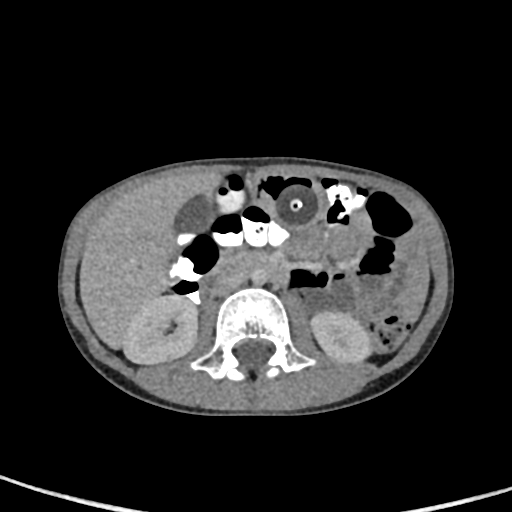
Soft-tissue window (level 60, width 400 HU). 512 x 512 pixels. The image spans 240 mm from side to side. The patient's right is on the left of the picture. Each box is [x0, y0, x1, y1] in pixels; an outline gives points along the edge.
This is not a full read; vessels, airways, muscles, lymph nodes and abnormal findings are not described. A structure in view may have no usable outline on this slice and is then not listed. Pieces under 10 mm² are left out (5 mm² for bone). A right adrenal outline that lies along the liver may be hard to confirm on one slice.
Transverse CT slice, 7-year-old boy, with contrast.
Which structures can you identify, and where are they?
[{"structure": "liver", "location": ["outline 192,172 215,173 221,180 211,190 195,191 177,205 170,223 174,246 167,262 165,285 134,311 125,326 120,345 115,349 94,329 82,302 80,271 88,234 104,209 125,192 158,178"]},
{"structure": "gallbladder", "location": ["[173, 192, 211, 233]"]},
{"structure": "stomach", "location": ["outline 257,172 297,174 314,179 319,185 323,197 319,218 310,226 300,230 292,230 282,225 251,198 250,183 252,176"]},
{"structure": "pancreas", "location": ["[222, 250, 264, 262]"]},
{"structure": "duodenum", "location": ["outline 257,258 269,258 281,263 286,269 286,274 283,280 276,280 263,268 253,269 243,273 227,274 218,282 215,287 213,298 210,300 202,300 202,281 214,269 224,264"]},
{"structure": "small intestine", "location": ["[215, 172, 245, 212]", "outline 374,191 384,191 398,199 423,234 429,277 418,317 414,320 400,309 383,311 362,320 336,310 306,310 285,292 284,284 291,268 315,268 322,262 318,259 292,259 282,252 281,247 294,233 318,223 321,223 321,244 326,247 332,229 349,228 354,213 365,206"]},
{"structure": "large intestine", "location": ["outline 251,204 260,207 281,225 289,233 289,238 277,246 255,247 244,244 225,248 218,263 200,281 198,305 187,297 168,291 168,272 178,251 176,237 180,234 204,232 217,216 240,212", "outline 321,176 338,178 347,184 360,185 370,191 364,205 352,213 347,227 332,227 329,230 328,242 326,245 323,243 324,209 326,201 319,182", "[365, 310, 412, 353]"]},
{"structure": "right kidney", "location": ["outline 167,295 185,298 196,307 197,332 191,349 184,355 158,363 142,364 131,361 123,351 124,335 130,321 143,305"]},
{"structure": "left kidney", "location": ["[311, 312, 371, 362]"]},
{"structure": "bones", "location": ["outline 246,289 261,289 276,297 285,312 292,347 303,357 314,360 313,364 288,372 276,365 274,367 277,372 269,376 267,373 273,367 268,362 276,351 275,344 266,338 248,336 238,340 231,348 231,353 238,362 235,369 243,376 241,379 230,379 226,375 214,378 204,369 194,369 191,366 213,349 221,306 230,296"]},
{"structure": "skin surface", "location": ["outline 244,157 305,158 371,170 415,189 438,215 447,234 453,261 451,307 427,356 391,389 354,405 305,415 184,413 142,401 116,387 90,365 74,343 60,308 57,278 62,243 80,208 106,187 144,170 188,160"]}]